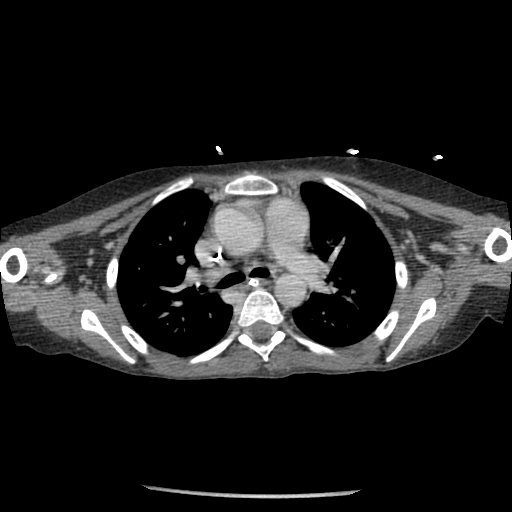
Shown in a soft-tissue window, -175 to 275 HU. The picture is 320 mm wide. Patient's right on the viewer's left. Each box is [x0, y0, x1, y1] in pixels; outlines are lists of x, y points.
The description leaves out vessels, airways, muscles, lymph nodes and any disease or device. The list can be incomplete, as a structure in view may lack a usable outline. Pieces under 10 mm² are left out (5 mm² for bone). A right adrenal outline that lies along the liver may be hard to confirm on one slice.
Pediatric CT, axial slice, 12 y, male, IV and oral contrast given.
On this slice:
[{"structure": "right lung", "location": ["outline 183,190 201,191 211,205 193,246 194,259 186,267 182,281 177,285 160,287 172,294 185,288 194,288 200,294 216,294 231,307 231,317 223,335 206,349 189,355 178,355 149,343 128,320 118,296 120,257 133,231 151,209 with a hole 178,254 186,259 183,265 175,260 with a hole 175,299 183,302 178,308 170,305"]},
{"structure": "esophagus", "location": ["[240, 278, 271, 292]"]},
{"structure": "spinal canal", "location": ["[250, 320, 269, 338]"]},
{"structure": "left lung", "location": ["outline 307,182 330,188 368,214 393,257 395,288 384,317 364,337 347,345 327,345 316,341 294,320 293,311 313,293 335,294 339,290 329,276 346,241 345,236 336,244 327,240 332,250 326,259 322,259 314,249 310,237 310,211 301,191"]},
{"structure": "bones", "location": ["[1, 247, 27, 282]", "outline 85,309 90,310 95,314 101,326 109,337 134,361 132,363 126,360 102,335 91,330 85,330 81,326 81,315", "[107, 259, 117, 287]", "outline 122,326 128,327 143,340 146,345 146,350 144,353 136,349 129,342 122,331", "outline 188,179 191,179 191,182 186,187 172,191 158,201 154,202 156,197 162,193 165,193 171,186", "outline 229,338 231,338 231,340 228,344 213,357 208,360 193,363 191,361 192,359 210,350", "[225, 175, 277, 194]", "outline 277,331 283,332 283,339 276,344 267,354 267,360 265,360 258,352 243,344 238,339 239,336 244,333 250,338 254,345 258,347 266,346 271,342 272,336", "[239, 289, 282, 325]", "[297, 338, 332, 353]", "outline 325,178 331,178 351,190 363,202 365,207 363,207 353,199 333,187 331,187 325,182", "outline 393,311 396,311 398,314 397,321 391,332 384,338 380,339 375,332 380,324", "outline 430,298 433,298 436,303 435,313 432,317 424,320 416,327 404,342 399,351 388,361 387,358 398,346 414,322 420,306 425,300", "[396, 262, 407, 287]", "[484, 227, 511, 262]"]},
{"structure": "skin surface", "location": ["outline 348,153 430,174 493,198 507,209 511,229 511,282 510,297 500,316 482,322 454,349 402,367 343,374 298,373 277,378 169,379 133,375 71,355 42,353 15,337 1,298 0,240 1,229 7,225 142,170"]}]